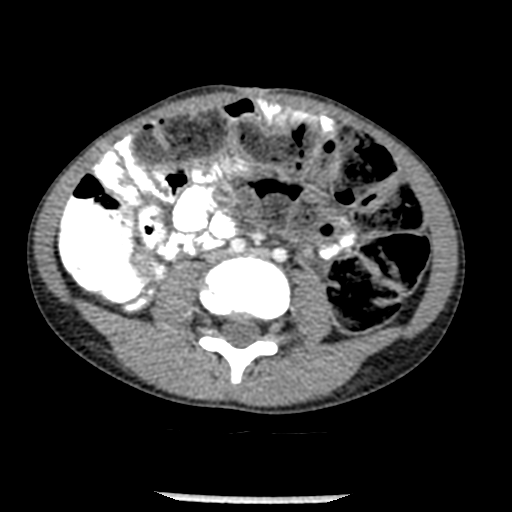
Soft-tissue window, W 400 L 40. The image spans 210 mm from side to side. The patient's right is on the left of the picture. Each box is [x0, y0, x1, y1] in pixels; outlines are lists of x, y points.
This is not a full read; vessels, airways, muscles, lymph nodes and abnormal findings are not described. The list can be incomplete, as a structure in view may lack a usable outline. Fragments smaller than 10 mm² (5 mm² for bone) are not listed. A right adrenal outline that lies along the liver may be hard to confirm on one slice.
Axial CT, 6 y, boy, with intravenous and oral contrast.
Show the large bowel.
Outline 88,170 126,201 142,244 166,266 157,295 137,313 125,314 108,301 84,290 62,263 59,233 64,210 74,185; outline 207,106 216,107 232,121 254,116 270,127 292,119 303,119 312,122 321,132 339,127 358,128 376,137 392,152 423,204 430,229 429,257 423,275 392,321 369,333 347,335 339,332 330,320 323,282 312,265 328,262 358,243 361,238 359,229 351,228 322,243 304,243 287,239 270,229 239,231 233,227 210,188 247,172 251,165 245,157 231,155 153,168 142,167 136,162 130,143 140,126.
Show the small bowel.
Outline 126,135 129,155 134,164 144,171 191,166 228,157 244,159 247,162 244,171 207,185 210,196 235,236 220,246 174,261 167,261 152,251 138,231 130,203 92,169 92,165; outline 244,96 258,97 293,110 325,116 332,119 335,123 330,128 323,129 313,119 296,116 289,117 276,124 269,124 252,113 245,113 232,118 220,105 226,100; outline 352,229 356,230 358,233 357,240 353,244 328,259 308,259 304,257 302,254 302,250 306,245 323,246 344,235.
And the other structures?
- Bone: outline 205,336 221,338 234,348 239,349 246,348 257,341 272,341 277,346 277,350 275,353 270,355 256,356 244,368 241,373 239,382 233,383 231,380 231,367 228,361 218,351 210,351 200,345 200,339; outline 248,256 274,265 287,281 289,303 276,317 262,318 245,311 233,310 227,314 214,313 200,299 201,291 208,287 206,276 213,268 225,260
- Body surface (skin): outline 206,85 291,88 331,98 363,115 407,146 433,172 459,223 464,246 464,280 457,308 445,333 433,350 409,372 352,401 306,413 266,415 199,407 151,395 116,379 78,355 50,327 33,295 26,257 30,224 42,197 74,158 108,129 164,98